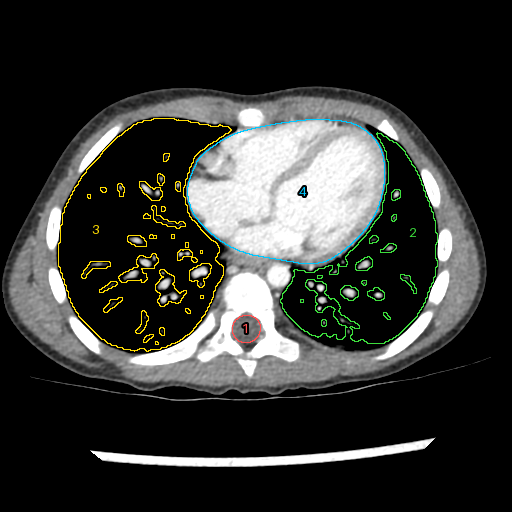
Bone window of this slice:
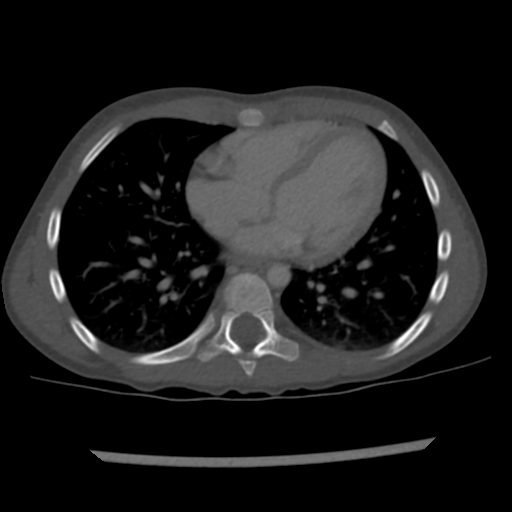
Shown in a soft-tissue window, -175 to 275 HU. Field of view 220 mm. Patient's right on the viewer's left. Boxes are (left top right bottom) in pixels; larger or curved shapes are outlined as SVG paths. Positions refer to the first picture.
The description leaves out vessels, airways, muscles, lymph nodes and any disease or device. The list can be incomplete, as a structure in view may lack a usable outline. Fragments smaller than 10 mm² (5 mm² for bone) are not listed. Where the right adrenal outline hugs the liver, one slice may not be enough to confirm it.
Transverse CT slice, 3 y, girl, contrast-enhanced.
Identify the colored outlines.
1: spinal canal
2: left lung
3: right lung
4: heart
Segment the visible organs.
Spinal canal: (232 315 260 342)
Right lung: outline M153 118H174L211 126L220 124L231 129L194 157L183 188L189 215L219 247L215 259L223 266V275L205 314L189 334L160 349L146 351L140 348L134 351L107 343L78 316L58 266V243L64 207L86 169L117 136L133 124Z with a hole M140 181L153 189L159 187L162 192L160 198L152 200L142 191Z with a hole M153 205L156 214L163 219L176 223L182 221L185 225L177 228L157 222L153 218Z with a hole M129 235H139L146 245L132 244L127 240Z with a hole M153 253L158 261L153 268L141 269L147 278L143 282L140 279L125 282L119 279L121 274L138 266L136 260L140 255L150 257Z with a hole M91 261H108L110 265L92 268L83 278L81 275Z with a hole M202 263L211 267L200 287L197 280L189 279V271Z with a hole M161 269L174 277L172 284L179 293L186 291L179 302L169 301L161 306L157 301L160 293L155 285L162 277Z
Left lung: outline M377 132L405 151L419 175L435 220V276L417 316L398 335L384 343L352 340L349 327L359 326L340 314L338 303L324 293V283L308 279L305 285L317 293L315 309L321 312L327 306L333 307V315L347 327L342 339L325 333L317 337L301 329L286 314L280 299L292 280L294 269L313 272L332 265L329 273L336 274L337 264L346 265L345 256L381 213L388 182V162Z with a hole M368 256L372 265L366 270H357L356 263Z with a hole M345 285L358 291L352 300L340 293Z with a hole M375 287L384 293L380 300L367 294Z
Heart: outline M305 119L351 122L366 130L378 143L384 161V184L379 205L367 227L340 253L318 263L252 255L220 241L198 221L188 202V181L198 158L234 133Z
Esophagus: (233 256 268 267)
Skeleton: (46 207 60 249); (48 268 65 302); (69 317 99 353); outline M115 126H119V129L116 134L85 168L79 171L81 161L85 155L103 135Z; outline M211 313L214 317V326L197 343L194 352L189 357L168 364L151 366L136 364L130 361V359L136 356L158 352L178 344L191 335Z; outline M245 272L256 274L269 288L275 330L282 337L298 345V356L293 361L271 354L248 357L247 354L266 334L259 319L248 311H244L233 320L230 331L231 338L242 349L240 354L234 355L223 351L207 361H201L198 358V354L207 347L218 331L221 317L227 310L224 299L226 287L234 276Z; (238 358 256 376); (239 108 263 126); outline M427 311H430L432 313V316L421 333L411 343L399 352L389 357L382 359L376 358L384 354L389 346L404 333L422 314Z; (378 120 397 139); (421 169 440 206); (429 270 449 304); (438 229 452 261)
Outer skin contour: outline M310 86L363 92L400 110L429 141L458 185L483 245L485 281L471 317L451 340L405 369L368 381L278 394H206L180 389H137L85 377L53 361L20 332L1 302V265L62 153L93 117L120 100L156 90L201 88L263 93Z